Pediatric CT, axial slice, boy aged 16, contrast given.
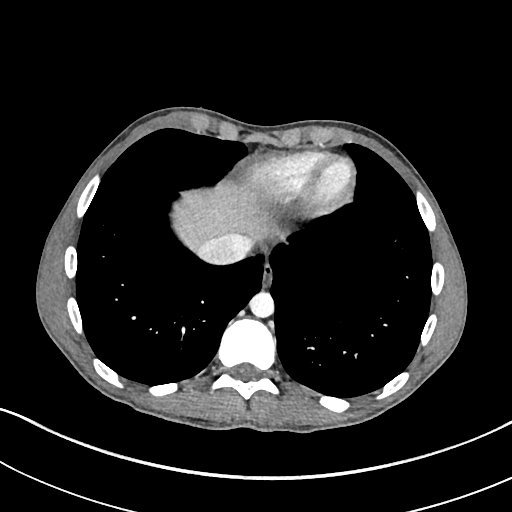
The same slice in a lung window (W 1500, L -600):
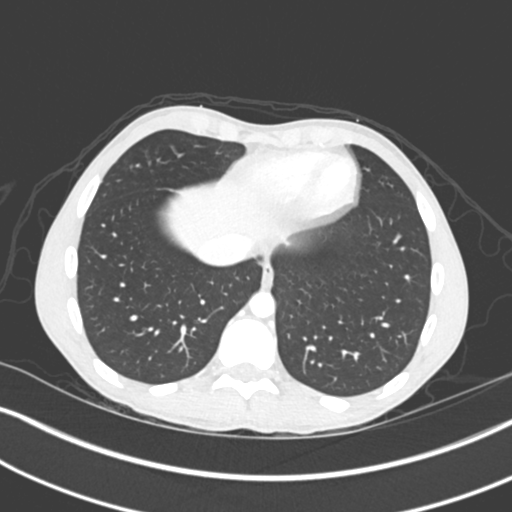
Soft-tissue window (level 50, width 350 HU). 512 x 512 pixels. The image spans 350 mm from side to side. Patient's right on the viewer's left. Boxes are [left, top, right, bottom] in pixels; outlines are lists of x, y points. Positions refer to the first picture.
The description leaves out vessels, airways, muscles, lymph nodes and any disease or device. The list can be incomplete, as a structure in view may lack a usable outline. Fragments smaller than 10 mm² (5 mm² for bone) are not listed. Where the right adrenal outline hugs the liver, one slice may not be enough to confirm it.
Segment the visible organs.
| Structure | Location |
|---|---|
| Vertebral canal | outline 241,362 249,362 254,366 256,373 253,379 244,381 237,378 234,375 234,369 236,365 |
| Right lung | outline 166,128 239,142 245,147 245,154 216,181 178,189 164,215 174,239 206,264 229,266 254,258 255,267 261,275 261,286 228,321 216,351 202,369 178,381 152,385 121,375 94,352 84,331 78,306 76,273 84,215 104,175 133,144 with a hole 183,325 186,332 180,342 179,329 |
| Left lung | outline 348,144 357,144 375,153 411,191 429,238 431,293 417,347 405,368 372,391 337,397 297,381 280,360 274,323 276,305 270,292 273,279 270,255 278,245 289,245 293,234 328,222 354,202 358,169 345,147 |
| Heart | outline 264,147 345,151 355,168 351,201 330,213 301,222 275,212 229,173 245,156 |
| Esophagus | outline 266,262 269,263 272,270 272,279 268,291 261,289 263,267 |
| Liver | outline 226,178 233,180 275,215 282,223 282,232 277,237 266,240 257,240 236,231 221,233 192,251 174,228 174,206 185,192 193,189 212,189 |
| Bone | outline 69,247 72,247 75,250 76,255 76,268 74,274 71,277 67,275 64,264 65,253; outline 70,298 74,299 79,311 81,319 80,332 78,332 74,327 68,313 67,304; outline 96,176 98,178 98,183 95,192 86,209 82,215 79,216 77,213 77,206 80,196 90,181; outline 95,359 100,361 117,375 117,380 121,384 121,387 110,383 96,371 94,367; outline 171,383 174,383 176,385 176,389 171,393 162,396 156,396 150,391 150,389 154,386; outline 223,374 226,374 231,378 239,380 244,383 250,381 259,381 263,378 267,378 276,387 277,393 272,393 264,389 259,389 256,390 246,399 236,389 232,387 226,386 213,388 213,384; outline 243,319 260,322 271,334 274,341 274,355 273,361 267,369 260,369 248,361 243,361 229,367 224,365 219,357 219,349 225,331 234,322; outline 323,396 329,396 344,400 348,404 348,406 341,412 332,411 320,403 320,400; outline 404,372 408,375 405,383 399,389 389,395 382,398 378,398 378,396 383,392 385,385; outline 419,192 426,200 433,212 435,218 435,226 432,230 430,230 427,227 418,208 417,194; outline 432,315 434,315 436,318 436,324 428,341 425,344 423,344 421,339 422,332 426,322; outline 437,263 443,268 444,281 440,291 436,294 432,290 431,278 433,267 |
| Body surface (skin) | outline 176,106 204,108 263,127 302,120 349,122 382,136 411,164 443,214 461,259 467,287 465,322 455,348 411,394 371,419 338,429 312,433 261,431 244,426 204,429 167,421 115,401 92,386 71,364 46,331 36,303 38,267 48,234 74,187 100,153 139,118 |